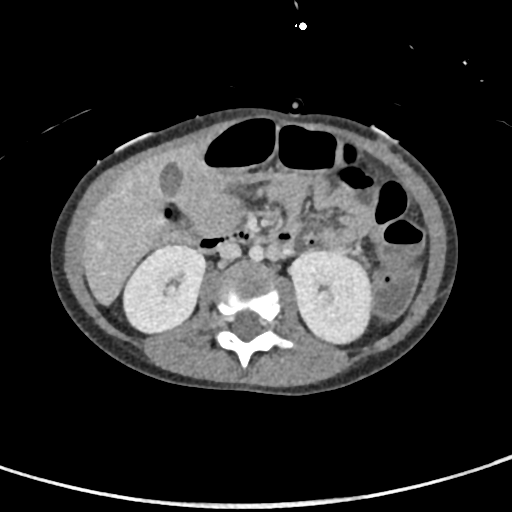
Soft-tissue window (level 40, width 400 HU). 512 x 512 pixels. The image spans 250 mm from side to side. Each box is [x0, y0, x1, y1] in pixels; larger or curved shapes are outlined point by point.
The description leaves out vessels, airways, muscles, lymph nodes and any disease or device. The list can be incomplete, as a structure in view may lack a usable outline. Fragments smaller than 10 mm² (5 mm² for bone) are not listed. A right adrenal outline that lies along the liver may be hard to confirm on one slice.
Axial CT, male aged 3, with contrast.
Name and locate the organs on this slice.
The spinal canal is at [230, 311, 263, 341]. The liver is at outline 197,140 205,140 205,145 192,162 185,165 169,159 158,169 155,186 162,206 159,231 111,302 101,303 90,289 85,266 85,234 93,212 110,187 131,167. Gallbladder at [156, 160, 185, 199]. Duodenum: outline 237,228 245,228 254,233 270,234 275,238 276,243 255,243 250,245 241,245 235,242 227,242 219,247 213,254 206,254 201,252 193,243 193,239 196,236 226,234. Small intestine at outline 200,156 207,169 221,173 278,170 317,175 354,164 364,166 380,181 371,214 372,223 382,229 376,251 367,235 357,240 348,254 330,249 296,253 288,245 280,244 275,232 284,226 286,215 279,204 267,199 263,181 232,188 248,201 247,212 238,225 220,233 194,233 187,217 174,202 185,184 185,168. The large intestine is at outline 166,203 173,204 186,218 187,225 193,235 191,239 193,246 173,242 164,244 153,251 145,254 161,231 163,224 163,206; outline 254,116 271,117 279,124 296,123 326,130 356,145 360,159 320,173 288,171 276,160 243,171 207,167 203,155 209,136 227,124; outline 390,177 399,180 409,193 409,207 404,216 424,230 426,250 421,275 410,304 397,318 387,321 372,310 373,280 380,266 378,249 384,238 384,229 375,224 373,213 380,186 384,179. Right kidney at outline 169,245 187,246 203,255 205,268 201,284 191,314 186,320 166,331 146,333 135,328 127,318 123,305 124,290 130,277 144,260 158,249. The left kidney is at outline 310,251 343,254 359,263 367,273 371,287 371,310 364,330 350,342 337,344 320,338 307,326 300,313 288,268 300,255. The skeleton is at outline 222,332 230,332 241,341 246,343 250,342 265,332 271,332 279,338 289,342 290,345 285,347 278,344 274,344 267,349 256,350 250,355 247,363 244,365 241,362 238,354 234,350 225,348 220,344 218,336; outline 270,292 276,293 277,303 279,306 277,313 270,320 264,318 256,311 248,307 239,309 231,314 225,314 220,310 220,306 228,302 228,299 231,294 236,296 240,301 247,302 254,298 264,296. Outer skin contour: outline 239,108 275,110 292,115 323,114 356,121 409,151 445,195 457,233 457,267 451,290 427,332 406,353 375,373 336,389 307,395 274,395 178,385 141,373 103,351 82,332 62,304 52,276 50,248 58,217 82,177 105,156 132,143 161,134 196,116.